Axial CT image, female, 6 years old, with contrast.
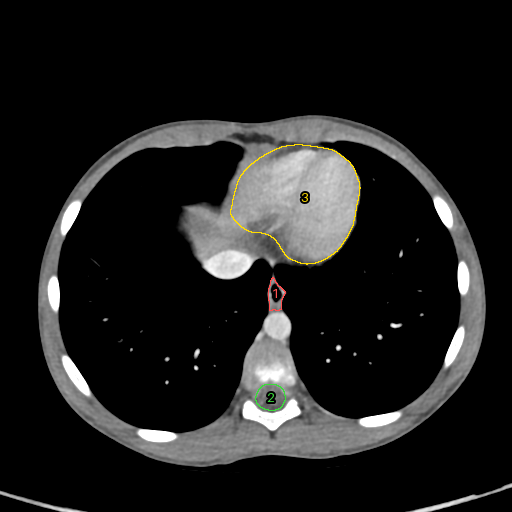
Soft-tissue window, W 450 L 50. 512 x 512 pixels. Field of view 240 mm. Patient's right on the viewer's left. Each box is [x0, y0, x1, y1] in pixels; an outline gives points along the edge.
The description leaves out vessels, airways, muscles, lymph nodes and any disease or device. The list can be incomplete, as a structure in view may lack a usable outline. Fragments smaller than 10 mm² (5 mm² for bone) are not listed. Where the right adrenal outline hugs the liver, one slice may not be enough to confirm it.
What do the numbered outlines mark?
1: esophagus
2: vertebral canal
3: heart
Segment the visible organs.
Right lung: outline 217,142 228,142 241,149 241,156 225,184 224,193 219,198 181,203 170,228 186,245 199,267 218,280 235,280 256,261 263,261 271,269 265,292 267,312 243,355 237,386 219,415 200,427 186,431 140,427 113,413 95,395 68,353 60,328 58,267 62,245 89,194 129,156 149,148 193,148
Liver: outline 193,205 200,205 214,212 223,211 239,228 249,233 256,240 258,247 255,250 228,247 203,261 200,260 195,252 194,241 182,223 186,209
Heart: outline 294,144 336,151 350,162 359,181 355,216 347,237 337,251 315,263 300,263 288,258 272,237 244,229 230,214 236,184 243,171 264,154
Vertebral canal: outline 264,384 276,384 283,389 285,400 280,408 275,410 268,410 260,407 256,403 256,393 258,389
Esophagus: [268, 277, 285, 310]
Left lung: outline 338,142 372,148 403,167 431,199 433,209 451,239 457,261 457,324 435,376 408,403 392,411 361,417 339,415 321,405 300,376 290,348 292,320 282,306 287,292 275,273 278,266 307,270 325,268 344,249 358,226 362,179 354,164 335,147
Bone: [47, 276, 59, 310]; [61, 201, 80, 234]; [62, 356, 89, 395]; [138, 430, 176, 442]; outline 291,399 295,400 300,412 297,415 285,420 273,430 269,429 258,421 244,417 242,412 244,404 247,401 252,402 259,410 263,412 273,413 282,410; outline 277,363 280,364 286,370 286,372 292,376 292,382 285,381 282,378 279,381 274,381 271,379 268,379 266,381 260,380 256,374 256,369 258,367 269,368; [360, 412, 400, 427]; [434, 196, 452, 227]; [445, 327, 464, 366]; [458, 262, 469, 294]
Body surface (skin): outline 303,115 342,118 385,134 426,169 455,205 479,261 485,296 482,338 467,375 435,411 411,430 373,449 342,457 266,456 185,469 152,459 109,437 83,419 61,394 50,373 40,335 38,296 42,265 68,199 104,156 150,128 185,120 262,122